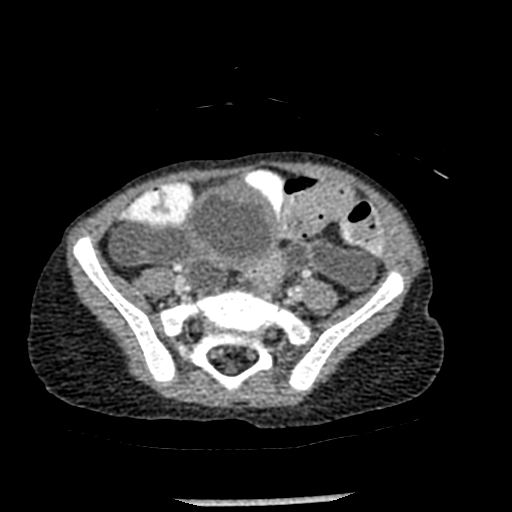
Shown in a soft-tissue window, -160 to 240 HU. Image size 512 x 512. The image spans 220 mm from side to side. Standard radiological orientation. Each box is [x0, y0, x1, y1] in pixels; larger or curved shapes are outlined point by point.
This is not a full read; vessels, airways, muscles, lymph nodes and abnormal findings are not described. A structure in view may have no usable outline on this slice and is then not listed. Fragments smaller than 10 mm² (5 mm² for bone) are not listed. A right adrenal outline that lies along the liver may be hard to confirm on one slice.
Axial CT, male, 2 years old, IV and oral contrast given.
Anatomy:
[{"structure": "small intestine", "location": ["outline 175,180 190,182 195,195 189,207 184,227 156,228 140,221 119,219 125,207 141,192 152,186", "outline 258,168 338,178 352,185 359,194 337,219 312,237 306,240 284,240 280,236 275,210 240,177 242,173"]},
{"structure": "urinary bladder", "location": ["outline 226,183 240,184 258,194 268,203 275,217 276,245 260,259 242,267 226,265 210,258 186,232 190,209 196,198 209,188"]},
{"structure": "large intestine", "location": ["[236, 248, 285, 298]", "[337, 196, 384, 260]"]},
{"structure": "bones", "location": ["outline 85,237 89,238 95,257 114,289 147,317 156,338 171,358 174,370 171,379 159,381 154,377 128,321 94,283 75,256 74,246 81,238", "outline 230,292 250,294 277,306 278,311 291,313 308,329 309,335 305,342 293,343 282,326 274,321 270,323 264,330 262,347 271,357 271,365 267,369 259,369 229,389 202,366 183,361 178,353 177,346 181,342 188,344 191,341 196,345 202,342 202,321 196,316 185,318 180,331 168,335 161,314 182,304 195,304 205,298 with a hole 224,342 254,346 260,358 238,376 224,376 205,357 213,345", "outline 392,272 399,274 402,278 403,286 401,291 337,343 306,389 293,387 290,383 293,370 311,350 320,336 326,330 362,308"]},
{"structure": "skin surface", "location": ["outline 281,151 322,154 361,170 390,191 412,217 427,251 432,309 443,339 441,364 427,388 406,402 384,409 322,425 281,429 232,420 119,417 78,407 49,391 30,361 27,344 29,318 40,274 69,225 88,208 151,170 188,160"]}]